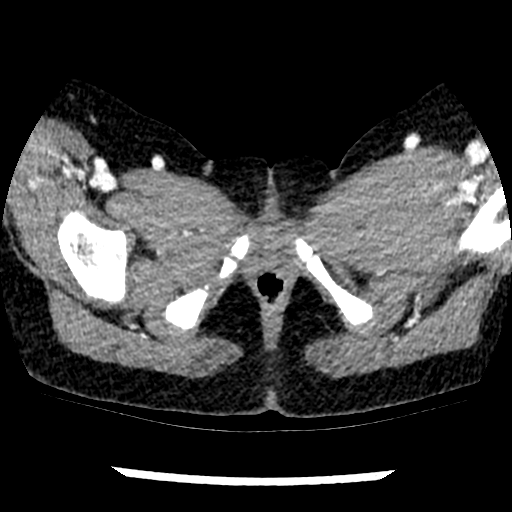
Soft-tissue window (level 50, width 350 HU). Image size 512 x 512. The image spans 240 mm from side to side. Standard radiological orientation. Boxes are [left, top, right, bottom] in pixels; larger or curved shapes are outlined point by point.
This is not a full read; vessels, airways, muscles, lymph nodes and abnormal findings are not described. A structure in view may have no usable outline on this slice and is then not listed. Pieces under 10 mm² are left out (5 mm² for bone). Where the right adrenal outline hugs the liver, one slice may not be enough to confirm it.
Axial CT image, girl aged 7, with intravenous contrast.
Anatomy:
- Rectum: [254, 270, 286, 312]; about 2.2 cm² on this slice
- Right proximal femur: outline 70,212 80,215 99,228 121,230 124,233 126,239 124,292 119,300 107,301 89,294 70,269 57,234 60,224; about 9.5 cm² on this slice
- Other bones: [165, 289, 207, 329]; [220, 257, 236, 277]; [231, 235, 249, 258]; outline 299,238 312,249 311,254 313,256 316,255 319,258 328,275 338,286 364,301 371,307 372,315 369,319 358,324 353,324 346,318 330,292 307,268 306,262 299,256 296,249 296,240; outline 500,187 504,196 504,203 495,214 493,221 498,224 506,219 508,220 510,228 508,239 498,248 496,247 490,251 474,251 466,247 460,249 460,239 462,235 480,208
- Outer skin contour: outline 75,82 86,82 111,93 172,128 211,156 247,154 271,160 294,155 337,160 373,126 427,92 434,89 449,92 483,140 510,206 507,210 511,223 510,301 480,374 464,387 420,401 361,414 313,419 271,413 203,416 147,410 79,397 37,379 20,353 1,302 1,208 35,127 55,98